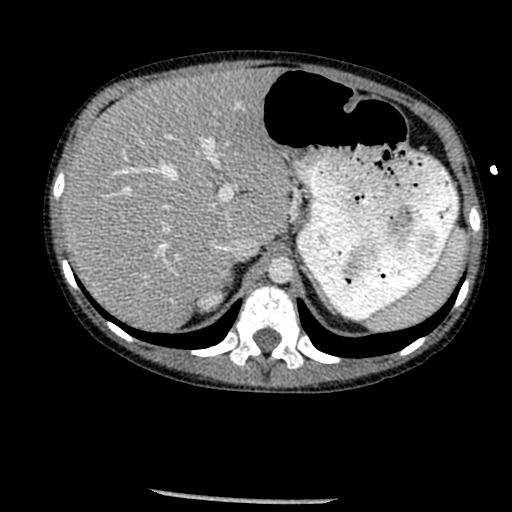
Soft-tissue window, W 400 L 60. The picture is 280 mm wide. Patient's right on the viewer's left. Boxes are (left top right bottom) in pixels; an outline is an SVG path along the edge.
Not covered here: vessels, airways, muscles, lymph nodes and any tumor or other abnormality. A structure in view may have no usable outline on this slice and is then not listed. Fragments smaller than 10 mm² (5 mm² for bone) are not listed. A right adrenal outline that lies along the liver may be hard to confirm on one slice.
Axial CT, 8 y, girl, with intravenous and oral contrast.
Outlined structures:
[{"structure": "spinal canal", "location": ["(253 329 281 350)"]},
{"structure": "right lung", "location": ["outline M235 304H238L237 313L225 335L216 343L210 344L206 347L189 348L161 345L136 337L125 329L131 328L149 334H188L198 330H203L217 323Z"]},
{"structure": "left lung", "location": ["outline M451 299V306L445 316L424 335L395 351L378 355H365L363 357L335 355L319 349L312 342L304 328L298 309L301 302L315 321L335 336L341 338H365L376 334L400 332L418 326L432 317Z"]},
{"structure": "liver", "location": ["outline M270 67L284 69L263 95L261 116L267 137L282 156L287 170L289 212L285 226L273 239L232 264V277L203 293L176 328L148 330L122 321L95 298L78 275L63 232L66 184L86 135L102 112L146 84L221 71Z"]},
{"structure": "spleen", "location": ["outline M457 229H462L466 233L464 255L456 281L439 306L422 320L405 327L390 330L368 329L364 323L366 319L415 290L430 276L440 260L449 236Z"]},
{"structure": "stomach", "location": ["outline M287 70L313 72L393 104L407 120V143L437 158L457 189V217L431 270L415 286L362 321L343 317L327 303L309 277L296 249L295 236L304 218L306 199L285 155L268 135L263 111L266 94Z"]},
{"structure": "right kidney", "location": ["(198 290 223 311)"]},
{"structure": "skeleton", "location": ["(53 174 64 196)", "(63 260 75 287)", "(108 322 131 340)", "outline M265 287L282 291L290 301L299 330L296 342L306 336L318 351L336 357L338 359L336 362L317 361L303 353L296 345L294 349L303 361L299 366L289 368L283 358H275L272 355L282 336L269 324L252 334L259 353L255 356L249 354L242 365L230 358L233 351L231 349L214 356L203 357L193 353L194 350L217 345L230 332L236 336L234 348L241 350L237 324L248 298L256 290Z", "(401 338 424 355)", "(456 281 468 305)", "(470 209 479 230)"]},
{"structure": "outer skin contour", "location": ["outline M221 50L297 52L371 68L425 95L458 128L481 181L487 211V255L477 294L461 327L445 346L421 364L371 385L329 393L211 389L163 377L128 361L96 340L72 311L50 264L43 227L46 179L65 126L94 91L128 70L169 58Z"]}]